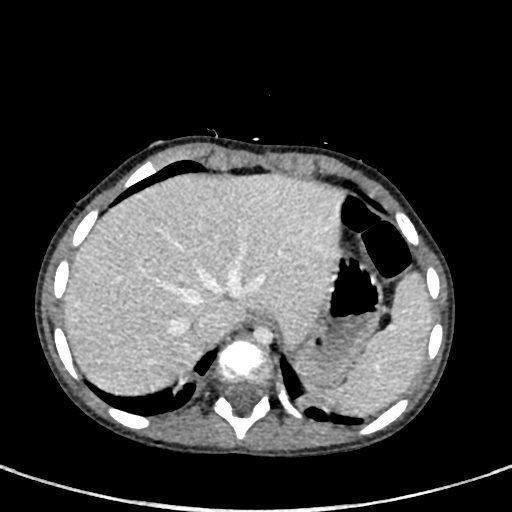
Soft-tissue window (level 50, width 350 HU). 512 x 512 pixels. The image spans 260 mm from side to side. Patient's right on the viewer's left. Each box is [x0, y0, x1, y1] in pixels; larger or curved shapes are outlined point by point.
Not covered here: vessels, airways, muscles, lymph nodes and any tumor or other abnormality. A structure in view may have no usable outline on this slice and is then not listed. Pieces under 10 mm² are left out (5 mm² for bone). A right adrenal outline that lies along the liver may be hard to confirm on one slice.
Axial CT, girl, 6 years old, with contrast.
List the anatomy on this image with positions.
| Structure | Location |
|---|---|
| Liver | outline 194,174 275,175 342,188 345,192 339,207 338,250 323,303 307,335 291,350 285,345 277,316 267,309 256,308 209,345 171,384 141,395 108,392 84,376 69,346 65,299 72,267 92,230 111,210 157,184 |
| Right lung | outline 188,385 192,386 192,391 188,399 184,403 168,411 159,411 157,413 144,414 127,411 125,409 115,407 102,398 100,395 100,393 104,393 115,398 128,399 154,398 157,401 165,404 173,400 181,392 183,392; outline 177,162 192,162 197,164 200,168 194,171 182,171 180,173 170,175 162,179 158,179 140,189 130,192 130,189 134,185 157,174 167,166; [197, 354, 212, 372] |
| Vertebral canal | [228, 381, 257, 412] |
| Esophagus | [245, 311, 276, 326] |
| Left lung | [283, 367, 299, 396] |
| Stomach | outline 340,252 355,255 372,271 381,286 381,306 373,332 344,375 330,385 315,386 299,375 293,355 318,320 |
| Spleen | outline 411,273 419,274 425,284 431,321 425,353 409,385 394,400 364,415 336,411 314,398 306,386 328,388 342,384 371,339 384,330 394,329 392,308 395,291 400,280 |
| Large bowel | outline 348,192 360,198 374,211 392,222 407,240 412,253 412,263 403,274 395,279 386,282 378,275 366,257 359,238 343,224 341,208 |
| Bone | [54, 263, 67, 296]; outline 57,330 60,330 65,337 71,357 74,374 72,374 66,368 58,353 55,342 55,333; [74, 212, 96, 244]; outline 113,409 120,410 136,416 140,416 144,418 147,423 143,427 129,427 124,425 111,415 110,411; [127, 163, 153, 184]; outline 263,398 267,400 268,409 245,431 243,436 241,437 239,437 236,434 233,426 216,411 217,402 220,399 223,399 229,404 231,412 234,416 238,418 247,418 252,414 256,405; [220, 342, 261, 375]; [280, 392, 297, 415]; outline 401,401 404,401 406,404 402,412 395,419 374,431 368,433 365,433 363,431 367,426 382,414; [397, 214, 417, 243]; [427, 270, 439, 296]; [428, 326, 441, 356] |
| Body surface (skin) | outline 203,135 268,144 307,144 360,160 380,172 399,190 437,244 453,285 451,346 441,377 427,402 390,437 359,449 308,457 178,453 136,443 114,433 83,412 58,383 44,355 35,321 38,274 55,232 85,194 144,146 164,139 |